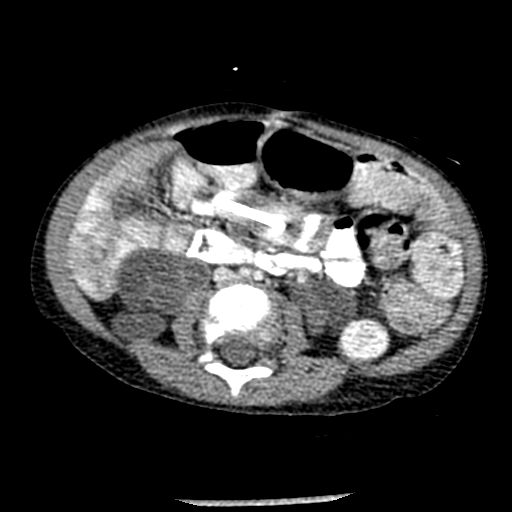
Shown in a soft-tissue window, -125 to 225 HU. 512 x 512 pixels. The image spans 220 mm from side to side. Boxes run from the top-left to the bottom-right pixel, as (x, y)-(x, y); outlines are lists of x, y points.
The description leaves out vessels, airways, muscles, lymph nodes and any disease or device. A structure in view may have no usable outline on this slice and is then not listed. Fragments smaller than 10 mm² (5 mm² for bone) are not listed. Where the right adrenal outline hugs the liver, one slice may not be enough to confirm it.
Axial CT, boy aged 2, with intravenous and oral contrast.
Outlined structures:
Stomach: outline (279, 125) (299, 128) (350, 152) (355, 162) (354, 177) (341, 196) (330, 201) (303, 199) (283, 191) (266, 177) (260, 164) (260, 150) (267, 135)
Small intestine: outline (154, 133) (170, 139) (188, 162) (218, 187) (270, 192) (309, 208) (329, 212) (348, 213) (378, 208) (405, 217) (415, 234) (440, 231) (455, 236) (461, 240) (463, 284) (455, 295) (445, 297) (421, 286) (405, 266) (380, 270) (368, 263) (361, 286) (350, 288) (338, 285) (325, 275) (312, 275) (302, 268) (275, 276) (250, 265) (215, 265) (166, 249) (139, 247) (122, 259) (117, 282) (108, 297) (101, 302) (94, 301) (79, 289) (68, 267) (66, 246) (72, 222) (88, 190) (105, 168) (125, 149)
Large intestine: outline (238, 117) (269, 119) (273, 125) (261, 141) (257, 152) (260, 180) (245, 188) (231, 189) (217, 184) (198, 169) (171, 134) (191, 125); outline (354, 150) (388, 156) (431, 184) (449, 208) (458, 235) (438, 229) (416, 231) (413, 222) (402, 213) (376, 205) (350, 205) (345, 198) (354, 185) (357, 174); outline (394, 275) (406, 277) (424, 291) (438, 298) (454, 302) (455, 308) (447, 323) (436, 331) (425, 335) (405, 334) (390, 326) (384, 318) (378, 302) (385, 283)
Right kidney: outline (121, 311) (135, 311) (151, 314) (163, 319) (166, 325) (163, 330) (154, 337) (140, 338) (130, 342) (121, 341) (115, 337) (111, 328) (112, 320) (115, 314)
Left kidney: outline (356, 319) (374, 320) (382, 323) (386, 328) (389, 336) (389, 343) (386, 350) (380, 356) (371, 360) (360, 360) (346, 355) (340, 349) (339, 337) (342, 330) (350, 322)
Bones: (201, 354)-(211, 360); outline (235, 284) (248, 285) (261, 290) (267, 297) (268, 312) (254, 327) (245, 330) (235, 328) (230, 331) (225, 330) (222, 335) (219, 335) (209, 343) (206, 338) (205, 321) (208, 320) (210, 300) (221, 289); outline (215, 362) (232, 370) (244, 370) (260, 366) (268, 368) (271, 370) (271, 373) (265, 377) (253, 377) (249, 379) (240, 386) (237, 394) (234, 395) (232, 393) (232, 388) (224, 378) (216, 373) (208, 371) (205, 368) (207, 364)
Skin surface: outline (219, 102) (241, 102) (321, 114) (412, 148) (438, 166) (456, 184) (481, 228) (487, 257) (487, 283) (472, 339) (457, 365) (439, 384) (420, 395) (336, 416) (252, 415) (219, 411) (162, 397) (117, 379) (80, 353) (42, 314) (31, 289) (31, 255) (44, 211) (64, 180) (90, 155) (123, 132) (158, 116)